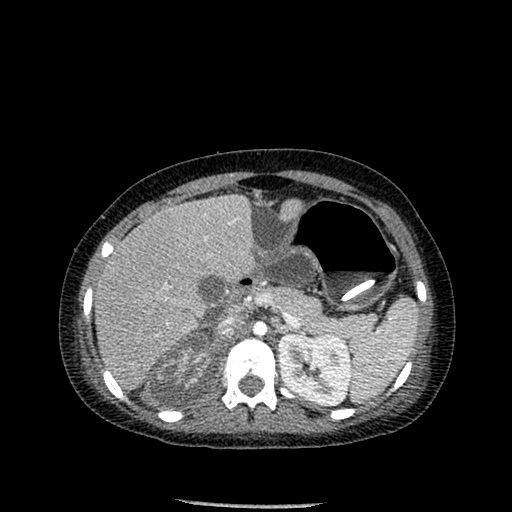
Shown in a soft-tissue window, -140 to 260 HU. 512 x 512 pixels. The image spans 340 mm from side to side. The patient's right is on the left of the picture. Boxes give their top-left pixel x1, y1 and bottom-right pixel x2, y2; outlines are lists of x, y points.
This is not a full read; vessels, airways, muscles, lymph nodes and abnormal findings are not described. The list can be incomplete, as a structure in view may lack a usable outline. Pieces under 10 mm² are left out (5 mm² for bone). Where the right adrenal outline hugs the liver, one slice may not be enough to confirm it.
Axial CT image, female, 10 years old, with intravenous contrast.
On this slice:
[{"structure": "spinal canal", "location": ["x1=238 y1=376 x2=263 y2=395"]},
{"structure": "liver", "location": ["outline [220, 196, 245, 196, 249, 200, 255, 269, 241, 273, 232, 282, 214, 270, 199, 273, 192, 283, 193, 295, 204, 309, 199, 325, 165, 349, 137, 386, 127, 389, 106, 367, 97, 342, 95, 298, 104, 268, 117, 246, 147, 219, 179, 204]", "x1=280 y1=199 x2=303 y2=221"], "area": "81.3 cm²"},
{"structure": "gallbladder", "location": ["x1=194 y1=273 x2=226 y2=306"], "area": "3.9 cm²"},
{"structure": "spleen", "location": ["outline [401, 297, 412, 298, 419, 312, 417, 332, 409, 354, 397, 374, 376, 397, 363, 403, 354, 403, 350, 398, 354, 351, 379, 325, 391, 305]"], "area": "18.9 cm²"},
{"structure": "stomach", "location": ["outline [324, 198, 347, 202, 366, 211, 395, 255, 397, 269, 391, 284, 377, 300, 362, 309, 341, 310, 333, 306, 324, 293, 316, 260, 293, 242, 300, 214, 311, 203]"], "area": "34.8 cm²"},
{"structure": "pancreas", "location": ["outline [273, 285, 292, 287, 314, 296, 328, 314, 337, 318, 373, 313, 376, 316, 375, 324, 370, 333, 352, 348, 342, 336, 332, 332, 312, 331, 298, 318, 280, 309, 262, 291, 265, 286]"], "area": "12.4 cm²"},
{"structure": "duodenum", "location": ["x1=237 y1=274 x2=255 y2=290"], "area": "1.1 cm²"},
{"structure": "left adrenal gland", "location": ["x1=276 y1=324 x2=305 y2=334"]},
{"structure": "right kidney", "location": ["outline [197, 332, 206, 334, 221, 352, 221, 371, 212, 391, 201, 403, 189, 409, 164, 410, 148, 405, 142, 398, 142, 391, 152, 367, 175, 343]"], "area": "19.8 cm²"},
{"structure": "left kidney", "location": ["outline [287, 333, 309, 338, 332, 335, 344, 341, 350, 361, 350, 379, 347, 392, 339, 403, 335, 405, 314, 403, 302, 398, 285, 385, 281, 377, 278, 348, 281, 337]"], "area": "19.2 cm²"},
{"structure": "bones", "location": ["x1=83 y1=289 x2=92 y2=314", "x1=102 y1=242 x2=113 y2=256", "outline [106, 371, 111, 375, 120, 387, 122, 393, 121, 397, 117, 397, 114, 395, 106, 385, 104, 381, 104, 373]", "x1=159 y1=411 x2=181 y2=422", "outline [248, 339, 255, 339, 264, 343, 273, 355, 276, 373, 273, 384, 276, 402, 273, 409, 262, 401, 256, 403, 253, 407, 242, 401, 230, 408, 222, 399, 227, 391, 227, 379, 224, 376, 224, 371, 228, 355, 233, 347] with a hole [250, 368, 265, 383, 262, 390, 253, 397, 243, 394, 237, 386, 238, 381]", "x1=280 y1=388 x2=292 y2=397", "x1=331 y1=409 x2=353 y2=419", "x1=394 y1=363 x2=411 y2=387", "x1=417 y1=282 x2=426 y2=300"]},
{"structure": "skin surface", "location": ["outline [255, 148, 320, 150, 376, 170, 404, 193, 435, 241, 453, 291, 453, 354, 434, 399, 419, 417, 405, 427, 362, 441, 326, 447, 185, 447, 133, 433, 104, 420, 74, 390, 60, 353, 58, 309, 68, 264, 86, 231, 126, 189, 157, 170, 200, 156]"]}]